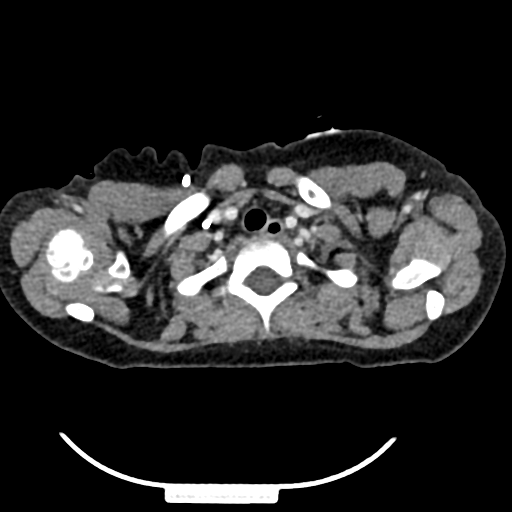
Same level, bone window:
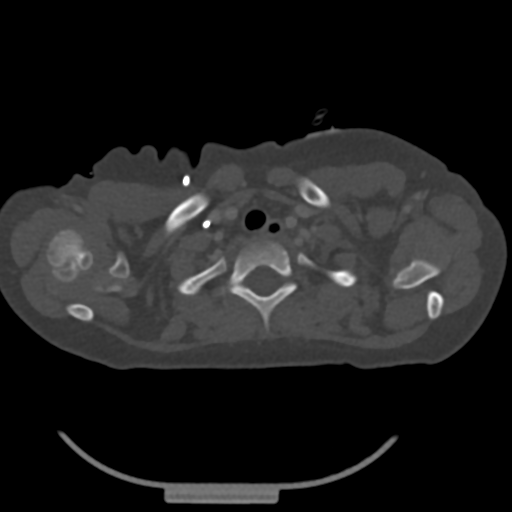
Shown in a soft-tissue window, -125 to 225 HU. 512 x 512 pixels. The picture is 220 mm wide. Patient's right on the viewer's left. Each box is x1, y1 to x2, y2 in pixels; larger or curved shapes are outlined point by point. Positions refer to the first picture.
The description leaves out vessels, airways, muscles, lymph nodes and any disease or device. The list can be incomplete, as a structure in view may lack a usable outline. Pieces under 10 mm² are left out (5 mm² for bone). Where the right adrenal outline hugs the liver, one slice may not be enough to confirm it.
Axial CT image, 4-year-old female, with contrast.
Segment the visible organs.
- Spinal canal: x1=248 y1=266 x2=280 y2=296
- Esophagus: x1=260 y1=218 x2=284 y2=237
- Bones: x1=47 y1=230 x2=92 y2=281; x1=66 y1=303 x2=93 y2=320; x1=108 y1=253 x2=129 y2=278; outline [198, 193, 202, 194, 207, 198, 207, 205, 197, 215, 189, 219, 181, 227, 170, 233, 167, 233, 165, 229, 165, 224, 172, 210, 188, 197]; outline [221, 257, 223, 257, 225, 260, 225, 270, 203, 283, 197, 292, 193, 295, 186, 295, 178, 290, 178, 286, 182, 281, 213, 265]; outline [268, 243, 278, 244, 287, 252, 291, 273, 288, 276, 283, 276, 269, 266, 262, 264, 251, 270, 241, 283, 260, 296, 268, 296, 286, 283, 294, 283, 296, 288, 272, 309, 266, 326, 260, 312, 243, 298, 231, 293, 228, 286, 237, 257, 244, 251, 249, 250, 253, 245, 263, 247]; x1=297 y1=253 x2=313 y2=266; x1=299 y1=178 x2=329 y2=207; x1=327 y1=269 x2=356 y2=287; outline [415, 259, 424, 260, 437, 266, 440, 269, 438, 274, 425, 280, 419, 285, 408, 289, 395, 287, 392, 283, 397, 273, 408, 266]; x1=426 y1=290 x2=444 y2=319
- Skin surface: outline [355, 128, 375, 130, 404, 140, 444, 164, 475, 191, 497, 221, 510, 247, 510, 260, 487, 314, 475, 332, 446, 357, 427, 363, 385, 367, 338, 363, 235, 368, 190, 366, 183, 369, 114, 367, 51, 343, 1, 300, 1, 202, 19, 192, 42, 186, 59, 188, 75, 176, 89, 178, 105, 156, 119, 150, 136, 154, 150, 146, 161, 159, 177, 152, 194, 166, 203, 151, 212, 146, 240, 148, 269, 143, 279, 146, 290, 142, 306, 144]